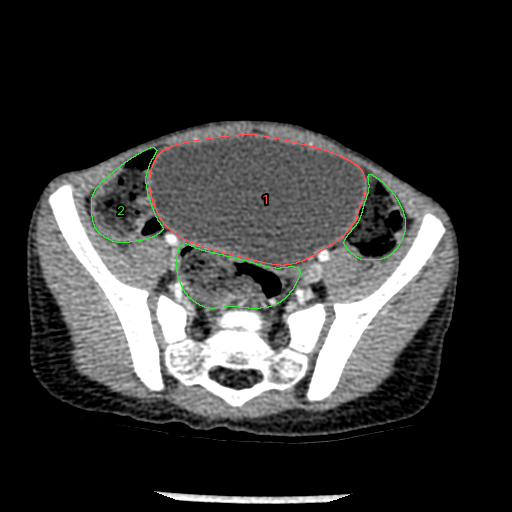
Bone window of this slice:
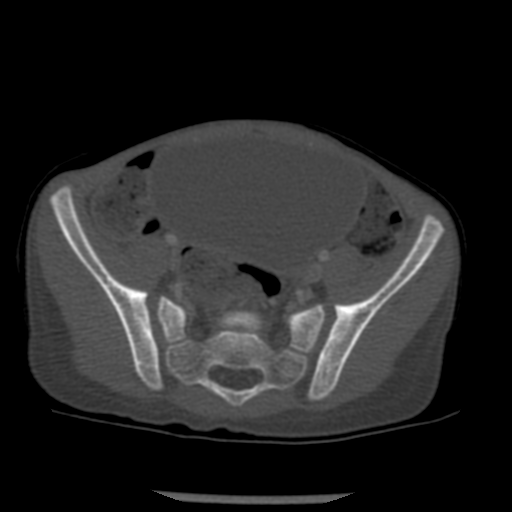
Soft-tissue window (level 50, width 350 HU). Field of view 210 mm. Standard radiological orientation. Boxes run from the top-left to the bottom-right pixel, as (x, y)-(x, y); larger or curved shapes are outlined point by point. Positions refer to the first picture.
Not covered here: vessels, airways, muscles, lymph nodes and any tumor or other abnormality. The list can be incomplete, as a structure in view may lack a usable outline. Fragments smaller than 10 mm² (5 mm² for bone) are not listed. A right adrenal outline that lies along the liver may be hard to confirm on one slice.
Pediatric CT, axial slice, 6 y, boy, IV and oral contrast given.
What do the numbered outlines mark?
1: urinary bladder
2: large intestine
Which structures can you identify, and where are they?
| Label | Position |
|---|---|
| Large intestine | outline (150, 147) (157, 150) (149, 164) (145, 182) (151, 205) (163, 229) (156, 235) (142, 240) (112, 241) (94, 227) (91, 216) (92, 194) (99, 183) (117, 167); outline (183, 243) (269, 267) (298, 267) (300, 274) (289, 294) (275, 305) (260, 308) (204, 307) (187, 296) (177, 276) (176, 257); outline (368, 174) (378, 178) (392, 191) (405, 217) (405, 231) (399, 245) (390, 255) (381, 259) (360, 259) (351, 253) (343, 243) (360, 217) (368, 192) |
| Urinary bladder | outline (238, 134) (257, 134) (314, 146) (356, 164) (365, 178) (365, 192) (356, 220) (345, 234) (302, 261) (280, 265) (209, 249) (173, 233) (159, 217) (150, 194) (150, 170) (156, 156) (175, 144) |
| Skeleton | outline (65, 185) (71, 188) (79, 221) (108, 271) (120, 282) (146, 295) (152, 332) (158, 348) (162, 384) (160, 389) (150, 388) (135, 371) (128, 341) (115, 310) (59, 228) (49, 199); outline (163, 297) (185, 310) (184, 339) (196, 345) (207, 346) (207, 340) (224, 328) (221, 320) (225, 314) (236, 311) (255, 314) (260, 321) (255, 332) (271, 351) (278, 355) (288, 349) (306, 357) (303, 375) (288, 387) (266, 389) (241, 405) (230, 404) (199, 383) (184, 383) (166, 365) (165, 352) (169, 344) (157, 318) with a hole (215, 365) (235, 369) (252, 367) (260, 370) (264, 378) (251, 388) (234, 390) (208, 377) (207, 372); (287, 304)-(325, 352); outline (426, 214) (438, 219) (444, 228) (430, 256) (368, 323) (346, 360) (335, 387) (321, 399) (310, 399) (308, 391) (318, 355) (336, 317) (334, 304) (358, 302) (379, 289) (408, 253) |
| Outer skin contour | outline (224, 120) (279, 121) (323, 133) (417, 187) (433, 198) (449, 216) (459, 248) (455, 304) (435, 390) (427, 404) (413, 416) (368, 429) (306, 438) (205, 431) (78, 409) (54, 397) (36, 378) (28, 345) (26, 240) (30, 217) (42, 191) (51, 181) (67, 172) (132, 152) (182, 128) |